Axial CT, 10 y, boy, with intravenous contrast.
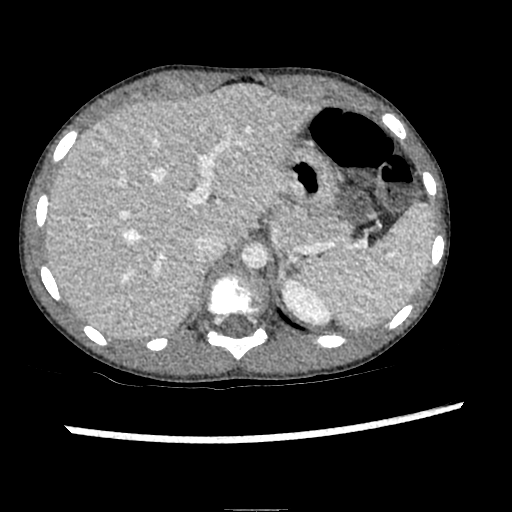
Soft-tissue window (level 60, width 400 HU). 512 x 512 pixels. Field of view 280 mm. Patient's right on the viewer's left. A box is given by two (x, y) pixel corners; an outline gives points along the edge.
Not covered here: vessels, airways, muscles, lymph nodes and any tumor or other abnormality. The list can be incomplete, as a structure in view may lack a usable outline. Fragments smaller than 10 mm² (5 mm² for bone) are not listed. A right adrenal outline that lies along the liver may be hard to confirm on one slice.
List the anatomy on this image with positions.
Spinal canal at outline (232, 314) (243, 315) (251, 322) (251, 330) (243, 337) (233, 338) (229, 336) (222, 328) (222, 324) (225, 319). Liver: outline (239, 83) (256, 84) (276, 94) (320, 106) (291, 139) (275, 199) (259, 215) (253, 230) (238, 243) (228, 245) (214, 232) (202, 233) (194, 240) (193, 249) (203, 260) (201, 273) (187, 311) (174, 327) (157, 335) (134, 339) (116, 338) (102, 332) (71, 307) (49, 258) (46, 239) (48, 207) (64, 161) (85, 132) (119, 110) (144, 102) (194, 99); 128.7 cm². Spleen at outline (416, 202) (426, 203) (433, 218) (431, 252) (421, 283) (411, 298) (382, 322) (362, 329) (343, 327) (331, 316) (319, 295) (302, 280) (300, 271) (303, 263) (334, 250) (370, 248); 28.1 cm². Stomach: outline (295, 145) (315, 152) (332, 168) (336, 180) (336, 204) (331, 214) (306, 218) (276, 205) (288, 155); 10.0 cm². Pancreas at outline (273, 208) (284, 210) (305, 219) (331, 217) (345, 220) (351, 224) (353, 231) (328, 241) (295, 245) (289, 251) (282, 251) (278, 248) (277, 244) (277, 227) (270, 215); 6.3 cm². Small intestine at outline (341, 184) (349, 184) (355, 187) (369, 201) (371, 211) (367, 221) (364, 223) (355, 224) (348, 219) (334, 216) (338, 207) (338, 187); 3.3 cm². Large intestine: outline (327, 105) (363, 114) (388, 132) (409, 162) (420, 192) (419, 198) (400, 211) (389, 211) (318, 149) (307, 125); 19.7 cm². Right adrenal gland: (191, 276)-(204, 309). Left adrenal gland at (275, 259)-(297, 285). Left kidney: outline (289, 279) (304, 284) (320, 299) (330, 314) (329, 321) (326, 324) (320, 325) (304, 322) (289, 310) (282, 297) (282, 286); 4.3 cm². Bones at (35, 195)-(48, 226); outline (43, 266) (45, 266) (51, 272) (56, 282) (59, 294) (58, 299) (54, 298) (49, 293) (41, 279) (41, 269); outline (71, 131) (74, 131) (76, 133) (75, 141) (67, 153) (61, 159) (55, 161) (53, 155) (56, 146) (60, 140); (84, 326)-(106, 345); (147, 338)-(167, 350); outline (259, 328) (261, 328) (267, 336) (264, 341) (250, 348) (238, 359) (229, 350) (221, 346) (214, 346) (208, 341) (207, 335) (211, 331) (215, 332) (218, 335) (239, 339) (251, 336); outline (225, 277) (228, 277) (230, 279) (234, 277) (237, 280) (237, 284) (240, 287) (245, 288) (250, 293) (249, 298) (255, 300) (258, 306) (258, 310) (256, 312) (249, 314) (238, 310) (236, 312) (230, 312) (227, 314) (218, 314) (209, 309) (213, 286) (217, 283) (218, 280); (317, 335)-(344, 348); (382, 114)-(405, 138); (389, 305)-(412, 328); (423, 172)-(436, 195); (431, 236)-(444, 264). Skin surface: outline (173, 64) (228, 68) (299, 67) (336, 72) (384, 97) (408, 120) (426, 144) (443, 176) (449, 206) (450, 237) (445, 269) (424, 314) (378, 357) (354, 369) (304, 379) (208, 383) (158, 381) (119, 371) (96, 360) (67, 339) (38, 308) (26, 285) (19, 257) (22, 204) (36, 163) (62, 125) (94, 96) (134, 74).